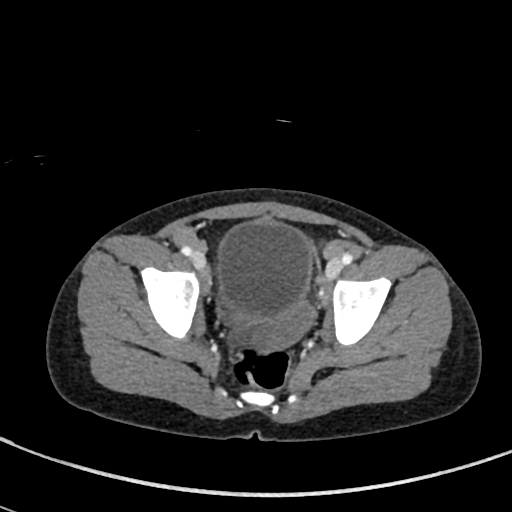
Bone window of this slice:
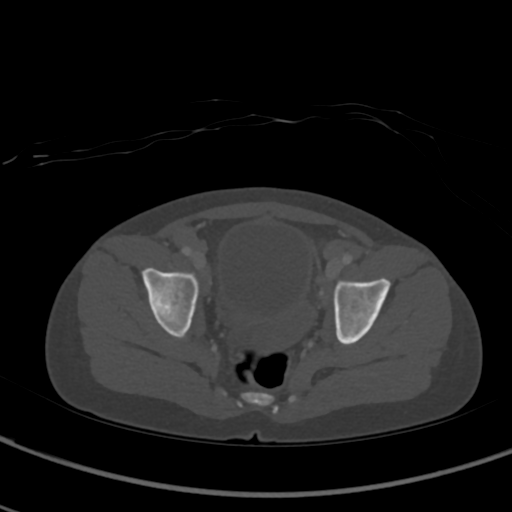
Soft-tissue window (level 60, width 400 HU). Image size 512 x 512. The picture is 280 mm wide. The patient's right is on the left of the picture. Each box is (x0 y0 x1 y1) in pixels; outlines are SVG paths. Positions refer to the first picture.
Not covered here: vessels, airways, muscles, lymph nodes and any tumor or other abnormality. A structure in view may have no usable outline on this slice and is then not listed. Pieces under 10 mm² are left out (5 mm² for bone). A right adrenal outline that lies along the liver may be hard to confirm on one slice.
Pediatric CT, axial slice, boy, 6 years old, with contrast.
Outlined structures:
| Organ or tissue | Where |
|---|---|
| Small intestine | outline M305 299L314 306L317 316L306 333L288 347L275 345L260 348L256 344H249L235 349L230 348L226 339L230 327L216 317L220 312L226 310L249 322H270L289 313Z |
| Urinary bladder | outline M251 220L280 222L296 228L306 237L311 253L310 275L303 297L288 312L266 321H251L234 313L224 303L219 288L217 256L220 244L232 227Z |
| Rectum | (228 346 291 391) |
| Skeleton | outline M147 267L164 272L193 273L195 276L198 282V295L190 326L183 337L179 338L169 334L156 321L150 308L141 273Z; (242 392 273 405); outline M382 277L390 282V286L372 326L356 342L352 344L341 343L336 337L334 322L333 293L336 284L339 280L371 281Z |
| Outer skin contour | outline M248 187L300 190L339 200L379 218L426 247L461 289L477 322L481 367L477 384L468 400L449 415L426 423L359 437L297 443L201 439L162 433L111 421L66 401L54 387L48 372L46 333L56 296L88 249L117 225L156 206L203 192Z |